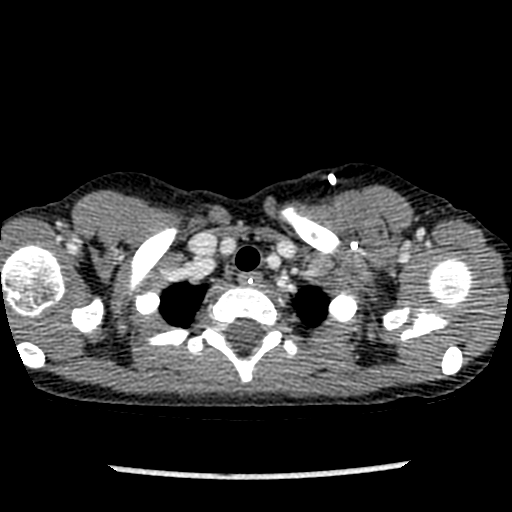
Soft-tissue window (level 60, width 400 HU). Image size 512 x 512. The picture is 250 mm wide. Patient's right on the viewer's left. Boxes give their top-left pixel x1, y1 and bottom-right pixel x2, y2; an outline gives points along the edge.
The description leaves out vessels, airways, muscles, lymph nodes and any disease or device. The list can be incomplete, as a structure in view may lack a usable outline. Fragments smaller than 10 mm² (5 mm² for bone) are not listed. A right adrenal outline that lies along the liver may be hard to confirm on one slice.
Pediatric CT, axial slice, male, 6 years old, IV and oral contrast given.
Structures:
- Spinal canal: outline [236, 318, 248, 318, 257, 323, 261, 328, 261, 339, 257, 346, 249, 352, 237, 351, 226, 341, 224, 333, 225, 330, 229, 323]
- Right lung: outline [177, 284, 186, 284, 194, 288, 201, 288, 203, 291, 201, 300, 197, 305, 197, 308, 193, 312, 191, 320, 184, 327, 171, 323, 164, 316, 160, 309, 160, 304, 162, 302, 164, 293]
- Left lung: outline [307, 288, 311, 288, 320, 292, 327, 301, 327, 307, 322, 319, 314, 325, 308, 324, 302, 318, 298, 312, 298, 308, 296, 305, 296, 299, 299, 293]
- Esophagus: x1=237 y1=271 x2=260 y2=287
- Bones: outline [27, 246, 36, 246, 52, 253, 59, 266, 64, 288, 59, 299, 34, 316, 23, 315, 16, 311, 7, 300, 8, 295, 3, 288, 2, 269, 6, 260, 20, 248]; outline [24, 342, 31, 343, 41, 350, 44, 356, 44, 361, 41, 366, 32, 367, 23, 361, 21, 353, 19, 351, 19, 344]; outline [95, 300, 98, 300, 102, 304, 103, 308, 100, 322, 89, 332, 83, 332, 73, 324, 71, 318, 72, 311, 75, 308, 82, 308, 88, 306]; outline [167, 228, 173, 229, 175, 232, 167, 249, 144, 277, 139, 282, 132, 285, 132, 262, 136, 251, 146, 240]; x1=136 y1=293 x2=159 y2=314; x1=152 y1=330 x2=186 y2=345; outline [222, 327, 223, 329, 217, 329, 216, 331, 223, 336, 226, 345, 236, 358, 241, 361, 249, 361, 257, 353, 262, 346, 262, 340, 269, 332, 278, 331, 281, 333, 279, 338, 280, 341, 278, 344, 266, 351, 254, 364, 251, 371, 251, 379, 249, 381, 243, 381, 239, 372, 227, 356, 220, 350, 210, 345, 204, 337, 201, 338, 202, 348, 199, 353, 193, 353, 189, 350, 187, 346, 190, 339, 201, 336, 208, 328, 211, 329]; outline [232, 288, 249, 288, 262, 292, 273, 304, 276, 311, 273, 323, 262, 323, 247, 316, 236, 316, 230, 322, 222, 322, 216, 319, 211, 307, 216, 304, 223, 294]; outline [287, 208, 291, 208, 292, 212, 297, 216, 305, 217, 310, 221, 330, 230, 337, 238, 337, 243, 329, 251, 323, 252, 306, 242, 299, 235, 294, 224, 283, 213, 283, 211]; x1=284 y1=340 x2=296 y2=354; outline [339, 295, 351, 297, 355, 302, 355, 312, 352, 317, 346, 321, 341, 321, 330, 311, 329, 306, 331, 301]; x1=384 y1=307 x2=409 y2=329; outline [422, 313, 432, 314, 445, 320, 443, 325, 444, 326, 441, 328, 433, 329, 428, 333, 402, 340, 400, 338, 401, 334, 405, 330, 411, 329, 418, 315]; outline [452, 259, 463, 263, 470, 273, 469, 275, 473, 281, 473, 289, 460, 306, 443, 307, 437, 304, 431, 297, 429, 287, 430, 283, 428, 280, 437, 265]; outline [451, 346, 456, 347, 461, 352, 462, 362, 460, 367, 455, 372, 451, 374, 446, 374, 442, 371, 441, 362, 447, 349]
- Skin surface: outline [347, 163, 366, 163, 389, 170, 471, 214, 510, 243, 510, 302, 489, 358, 468, 383, 437, 397, 375, 405, 168, 408, 67, 399, 48, 393, 34, 381, 18, 351, 1, 303, 2, 220, 24, 209, 56, 200, 94, 178, 113, 172, 139, 172, 183, 188, 243, 196, 282, 180]